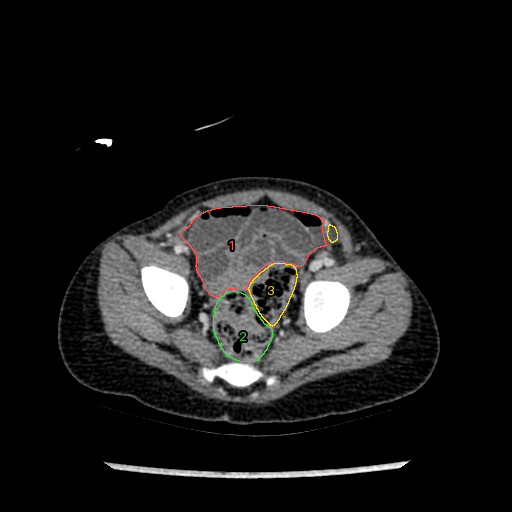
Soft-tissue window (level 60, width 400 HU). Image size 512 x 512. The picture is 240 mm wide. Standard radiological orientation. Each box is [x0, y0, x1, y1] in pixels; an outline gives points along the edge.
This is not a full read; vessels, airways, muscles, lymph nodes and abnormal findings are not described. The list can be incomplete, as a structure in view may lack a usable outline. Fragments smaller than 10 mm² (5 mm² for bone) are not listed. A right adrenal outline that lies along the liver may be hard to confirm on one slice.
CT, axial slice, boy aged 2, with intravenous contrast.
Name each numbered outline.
1: small intestine
2: rectum
3: large intestine
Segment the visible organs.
Small intestine: outline 246,205 267,205 315,214 324,220 322,231 326,245 312,251 301,266 282,261 270,262 245,289 229,288 213,296 208,293 196,270 196,254 181,237 180,231 207,210
Rectum: outline 230,291 245,294 263,322 272,329 272,337 267,349 255,361 239,361 228,356 214,334 215,305 221,296
Large intestine: [248, 263, 297, 326]; [327, 224, 337, 242]
Bones: [141, 265, 188, 317]; [203, 363, 260, 385]; [268, 378, 273, 383]; [304, 281, 349, 332]
Skin surface: outline 242,176 294,179 333,194 363,220 413,280 433,312 439,336 435,366 416,391 396,401 344,415 299,423 239,426 163,413 131,399 91,389 71,374 58,344 58,318 66,289 88,254 118,230 151,214 179,194 209,182